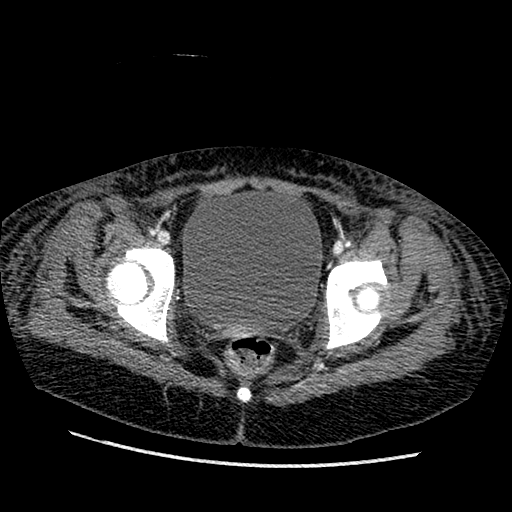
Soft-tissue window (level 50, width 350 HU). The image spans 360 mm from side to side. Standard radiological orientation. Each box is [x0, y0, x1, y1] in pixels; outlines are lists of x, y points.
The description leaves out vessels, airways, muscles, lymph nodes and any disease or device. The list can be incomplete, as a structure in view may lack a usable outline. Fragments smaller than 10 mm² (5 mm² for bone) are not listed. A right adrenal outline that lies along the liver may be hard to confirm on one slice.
Axial CT, girl aged 12, IV contrast given.
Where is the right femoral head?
Outline 122,263 131,263 138,266 145,277 146,289 142,296 136,301 121,302 117,300 108,290 107,279 109,273 111,270; 6.3 cm².
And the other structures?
- Urinary bladder: outline 240,192 267,192 295,198 311,211 319,228 321,255 314,301 305,316 284,331 236,332 214,327 193,313 184,294 182,246 190,214 205,200; 84.6 cm²
- Rectum: outline 245,335 263,336 270,340 275,347 275,359 272,367 263,375 255,378 245,378 234,373 226,367 223,359 224,350 228,342 234,338; 9.2 cm²
- Left femoral head: outline 366,289 373,290 378,297 378,303 370,309 364,308 359,302 360,293; 1.6 cm²
- Other bones: outline 138,248 160,249 172,259 174,280 166,311 165,336 167,340 158,339 140,331 125,321 117,312 117,305 120,302 134,302 137,304 147,298 154,290 155,284 151,272 143,264 135,264 127,260 126,253; [238, 388, 250, 400]; outline 376,260 381,263 386,282 384,284 376,281 362,282 350,288 347,295 355,310 366,314 378,313 379,321 367,335 357,341 327,347 330,331 326,290 331,271 346,262
- Skin surface: outline 235,145 299,148 360,164 427,197 484,242 510,279 510,295 487,363 461,403 418,425 346,445 280,450 208,445 147,433 58,399 34,382 16,344 1,296 2,221 39,196 143,160 186,150